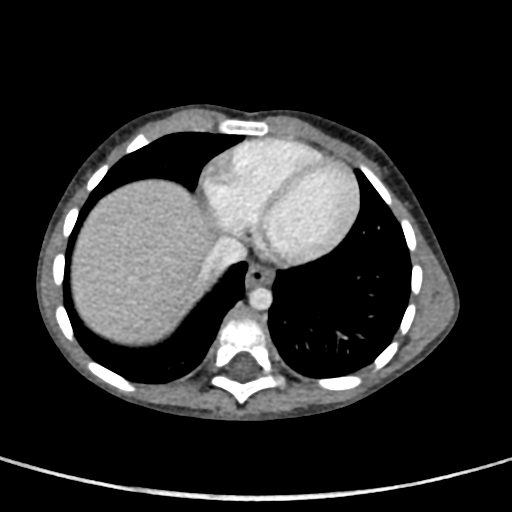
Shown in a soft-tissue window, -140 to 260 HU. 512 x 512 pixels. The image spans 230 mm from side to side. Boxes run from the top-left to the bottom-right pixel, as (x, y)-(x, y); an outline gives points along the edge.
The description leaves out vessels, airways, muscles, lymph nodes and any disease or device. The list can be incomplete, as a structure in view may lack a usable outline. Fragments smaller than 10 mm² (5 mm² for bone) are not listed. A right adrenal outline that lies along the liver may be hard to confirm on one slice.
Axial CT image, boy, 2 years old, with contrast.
On this slice:
Spinal canal at outline (240, 352) (244, 352) (252, 356) (258, 366) (258, 371) (254, 378) (250, 381) (243, 383) (235, 381) (230, 376) (225, 367) (226, 364). Right lung at outline (235, 265) (241, 268) (241, 297) (223, 316) (203, 358) (183, 375) (164, 382) (128, 379) (96, 361) (76, 337) (67, 298) (82, 325) (100, 339) (131, 350) (155, 348) (179, 330); outline (181, 132) (235, 135) (240, 139) (210, 158) (201, 168) (191, 188) (163, 177) (135, 179) (115, 187) (99, 198) (88, 211) (71, 244) (82, 208) (108, 171) (128, 154) (164, 136); 22.7 cm². Left lung at outline (358, 173) (366, 178) (401, 228) (411, 266) (407, 303) (389, 342) (371, 361) (339, 375) (308, 375) (287, 363) (270, 332) (268, 319) (274, 302) (274, 284) (279, 272) (303, 268) (320, 260) (345, 239) (360, 213) with a hole (335, 327) (348, 334) (350, 340) (337, 343); 33.5 cm². The heart is at outline (266, 136) (302, 142) (341, 161) (351, 171) (358, 191) (355, 217) (341, 239) (324, 253) (288, 267) (272, 264) (245, 239) (216, 226) (200, 198) (202, 175) (215, 157) (240, 143); 30.5 cm². Esophagus: outline (254, 263) (262, 265) (274, 272) (274, 276) (270, 285) (258, 285) (249, 288) (247, 287) (246, 275) (250, 266); 1.1 cm². Liver: outline (144, 180) (168, 181) (186, 190) (209, 217) (216, 236) (194, 285) (197, 299) (171, 333) (160, 341) (125, 345) (98, 334) (84, 321) (72, 294) (71, 270) (78, 240) (97, 205) (119, 188); 36.4 cm². Bones at (54, 256)-(63, 282); (56, 308)-(71, 337); (64, 210)-(77, 233); (88, 167)-(105, 188); (90, 363)-(131, 390); (128, 136)-(146, 150); outline (217, 377) (223, 377) (241, 384) (248, 383) (260, 378) (270, 377) (275, 381) (275, 383) (272, 386) (265, 387) (253, 392) (241, 401) (228, 390) (216, 385) (213, 381); outline (246, 321) (254, 323) (262, 334) (263, 345) (267, 352) (269, 362) (269, 367) (267, 369) (264, 368) (254, 356) (246, 350) (236, 352) (226, 363) (222, 365) (219, 365) (217, 362) (218, 351) (221, 346) (222, 331) (231, 322); outline (229, 120) (243, 122) (260, 122) (263, 123) (267, 129) (261, 135) (249, 133) (229, 133) (221, 128) (222, 124); (321, 376)-(358, 389); outline (364, 169) (367, 169) (371, 172) (385, 188) (390, 197) (389, 201) (385, 200) (378, 192) (367, 177) (364, 172); (376, 344)-(396, 366); (401, 306)-(414, 331); (402, 221)-(415, 248); (412, 267)-(421, 291). Skin surface: outline (196, 104) (314, 114) (363, 134) (385, 152) (423, 210) (450, 269) (458, 295) (457, 315) (451, 329) (425, 358) (351, 404) (312, 415) (261, 421) (204, 419) (151, 409) (103, 389) (73, 366) (50, 335) (38, 304) (38, 259) (50, 220) (78, 170) (116, 130) (151, 112).